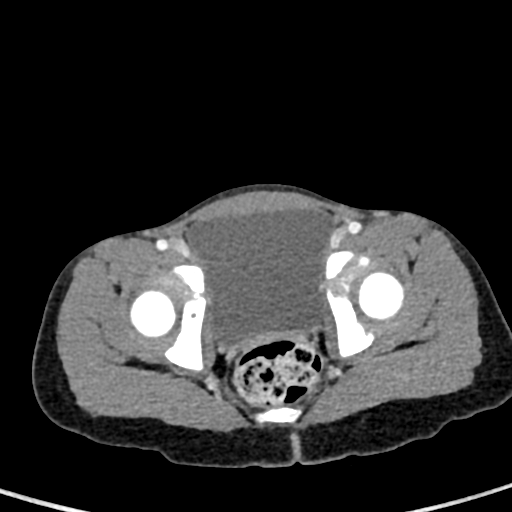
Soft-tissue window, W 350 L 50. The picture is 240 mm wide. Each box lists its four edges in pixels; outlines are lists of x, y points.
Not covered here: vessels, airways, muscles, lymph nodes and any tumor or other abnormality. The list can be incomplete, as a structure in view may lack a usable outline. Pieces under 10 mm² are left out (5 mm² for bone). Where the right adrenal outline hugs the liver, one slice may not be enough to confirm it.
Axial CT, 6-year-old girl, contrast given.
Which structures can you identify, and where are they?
- Right femoral head: left=131, top=290, right=174, bottom=337
- Urinary bladder: outline (287, 207) (321, 208) (336, 221) (322, 257) (319, 324) (308, 334) (257, 333) (230, 344) (219, 344) (214, 333) (204, 271) (185, 231) (193, 222) (204, 218)
- Rectum: outline (274, 337) (297, 338) (313, 344) (323, 358) (323, 372) (314, 391) (302, 402) (274, 408) (252, 407) (237, 395) (232, 386) (230, 371) (243, 349)
- Left femoral head: left=359, top=273, right=402, bottom=318
- Other bones: outline (183, 265) (196, 266) (201, 270) (203, 275) (203, 291) (199, 294) (205, 300) (200, 330) (202, 367) (198, 370) (178, 365) (170, 361) (165, 355) (166, 351) (173, 346) (181, 331) (185, 304) (195, 298) (191, 288) (174, 271) (176, 267); left=258, top=408, right=299, bottom=422; left=326, top=251, right=352, bottom=278; outline (328, 291) (334, 297) (345, 297) (350, 302) (356, 321) (363, 328) (366, 335) (370, 333) (373, 336) (371, 343) (367, 347) (351, 355) (341, 355) (338, 344) (336, 321) (327, 297); left=360, top=257, right=368, bottom=265
- Outer skin contour: outline (260, 183) (297, 186) (358, 207) (412, 212) (452, 233) (477, 261) (502, 311) (510, 320) (510, 401) (457, 421) (427, 439) (392, 451) (279, 470) (219, 471) (180, 465) (147, 451) (91, 441) (52, 421) (40, 407) (34, 393) (32, 358) (48, 296) (64, 267) (77, 254) (101, 240) (161, 224) (224, 190)